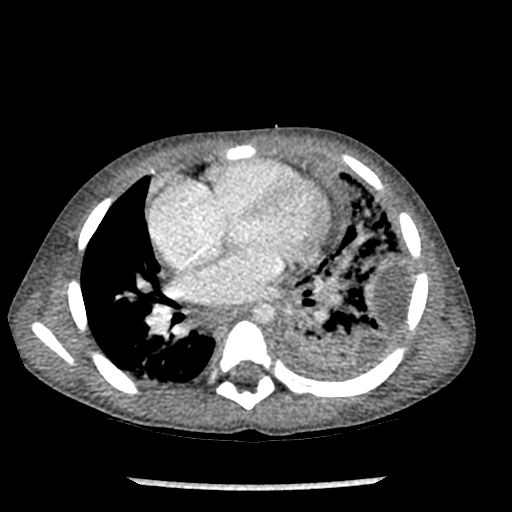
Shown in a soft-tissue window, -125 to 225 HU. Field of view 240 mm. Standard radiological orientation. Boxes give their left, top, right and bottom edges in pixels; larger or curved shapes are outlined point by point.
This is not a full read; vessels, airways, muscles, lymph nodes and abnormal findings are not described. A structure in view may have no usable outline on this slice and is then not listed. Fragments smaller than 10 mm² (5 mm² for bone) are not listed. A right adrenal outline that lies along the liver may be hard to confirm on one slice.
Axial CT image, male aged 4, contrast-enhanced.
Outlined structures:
| Organ or tissue | Where |
|---|---|
| Right lung | outline (142, 179) (148, 180) (143, 219) (157, 266) (150, 269) (144, 262) (143, 273) (132, 268) (135, 289) (124, 288) (113, 296) (111, 302) (125, 299) (131, 304) (146, 304) (149, 309) (141, 319) (144, 339) (148, 343) (158, 339) (160, 343) (138, 364) (124, 367) (107, 354) (94, 335) (82, 293) (82, 269) (88, 245) (104, 217); outline (194, 336) (211, 339) (213, 342) (209, 357) (205, 364) (195, 375) (189, 378) (182, 377) (184, 372) (179, 362) (177, 362) (175, 365) (177, 370) (175, 374) (170, 371) (166, 371) (164, 368) (166, 363) (164, 357) (161, 359) (157, 367) (154, 369) (147, 369) (146, 364) (152, 357) (158, 354) (164, 356) (178, 343) (185, 347) (185, 352) (187, 355) (190, 351) (196, 350) (197, 347) (193, 339) |
| Heart | outline (252, 157) (274, 157) (288, 162) (322, 186) (330, 207) (330, 228) (325, 244) (304, 272) (272, 295) (238, 304) (188, 303) (171, 288) (157, 262) (147, 224) (149, 198) (160, 183) (180, 171) |
| Esophagus | left=203, top=307, right=247, bottom=326 |
| Spinal canal | left=231, top=361, right=260, bottom=386 |
| Left lung | left=365, top=212, right=396, bottom=253 |
| Bones | outline (36, 322) (43, 325) (50, 331) (72, 358) (73, 361) (71, 363) (65, 360) (36, 335) (32, 329) (32, 325); left=68, top=282, right=86, bottom=329; outline (107, 199) (110, 200) (107, 209) (93, 233) (81, 249) (79, 247) (79, 236) (86, 220) (93, 210) (100, 203); outline (95, 354) (99, 354) (104, 357) (123, 373) (131, 381) (136, 391) (134, 393) (128, 393) (114, 387) (100, 373) (97, 368) (93, 358); left=210, top=368, right=217, bottom=382; outline (265, 376) (267, 376) (271, 380) (273, 384) (273, 389) (250, 409) (246, 409) (236, 401) (218, 393) (216, 390) (224, 382) (228, 382) (235, 388) (235, 390) (239, 394) (245, 391) (254, 394) (258, 390) (257, 388) (260, 380); left=220, top=321, right=270, bottom=371; left=227, top=145, right=254, bottom=159; outline (398, 349) (402, 349) (403, 352) (399, 362) (390, 374) (370, 390) (352, 396) (317, 396) (308, 391) (296, 392) (279, 379) (274, 371) (276, 362) (280, 361) (291, 372) (307, 379) (328, 382) (346, 381) (373, 369); outline (344, 156) (349, 156) (357, 160) (372, 171) (379, 180) (381, 187) (378, 189) (366, 181) (344, 160); left=400, top=213, right=420, bottom=256; left=408, top=273, right=427, bottom=329 |
| Skin surface | outline (279, 126) (322, 128) (354, 138) (386, 159) (418, 193) (449, 248) (474, 317) (474, 346) (462, 370) (432, 395) (392, 415) (361, 425) (288, 437) (249, 433) (214, 435) (137, 427) (75, 401) (36, 377) (16, 344) (10, 309) (35, 254) (72, 196) (110, 162) (153, 140) (190, 132) |